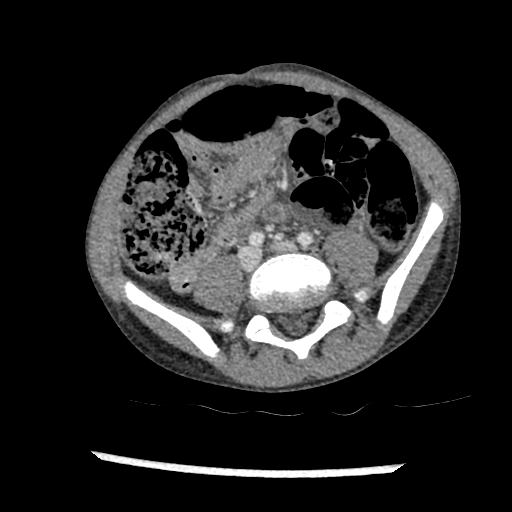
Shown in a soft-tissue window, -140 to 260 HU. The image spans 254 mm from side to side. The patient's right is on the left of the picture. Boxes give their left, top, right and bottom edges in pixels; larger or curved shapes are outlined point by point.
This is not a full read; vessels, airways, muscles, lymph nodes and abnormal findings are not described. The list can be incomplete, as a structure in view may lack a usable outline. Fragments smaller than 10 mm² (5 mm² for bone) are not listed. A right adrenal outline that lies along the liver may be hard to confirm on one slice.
CT, axial slice, male, 9 years old, IV contrast given.
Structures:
- Small intestine: outline (267, 83) (294, 84) (348, 96) (387, 125) (390, 137) (373, 143) (364, 159) (367, 180) (364, 225) (367, 237) (351, 227) (357, 206) (343, 183) (329, 174) (309, 175) (295, 183) (287, 193) (286, 207) (293, 220) (291, 223) (269, 222) (261, 230) (254, 229) (243, 244) (212, 257) (201, 268) (192, 291) (181, 296) (170, 288) (167, 279) (207, 246) (210, 224) (204, 205) (192, 188) (190, 164) (176, 134) (183, 131) (204, 142) (231, 143) (268, 131) (275, 124) (279, 112) (272, 96) (260, 86)
- Large intestine: outline (230, 85) (261, 88) (275, 104) (276, 119) (265, 131) (234, 141) (207, 141) (183, 129) (175, 134) (187, 162) (191, 190) (207, 221) (207, 241) (199, 252) (165, 277) (149, 279) (137, 275) (122, 261) (115, 238) (117, 203) (130, 160) (141, 141) (155, 128) (167, 120) (179, 118) (207, 94); outline (316, 176) (328, 176) (336, 179) (351, 197) (356, 209) (351, 223) (344, 229) (332, 232) (309, 229) (304, 227) (291, 213) (288, 207) (288, 197) (292, 188) (301, 181); outline (385, 140) (394, 142) (408, 157) (420, 196) (420, 211) (413, 231) (397, 253) (383, 250) (373, 240) (366, 226) (369, 190) (366, 157) (376, 143)
- Skeleton: outline (128, 282) (154, 301) (198, 324) (207, 333) (216, 346) (217, 351) (215, 355) (207, 355) (175, 326) (158, 315) (133, 303) (126, 295) (125, 285); left=222, top=322, right=231, bottom=330; outline (333, 300) (340, 302) (349, 310) (349, 315) (346, 321) (332, 328) (313, 343) (310, 346) (307, 355) (303, 358) (300, 358) (289, 348) (263, 341) (255, 341) (246, 335) (246, 328) (251, 319) (260, 315) (267, 320) (269, 329) (274, 336) (287, 342) (303, 338) (313, 333) (318, 328) (324, 319) (325, 305); outline (289, 253) (311, 256) (322, 262) (329, 271) (328, 282) (323, 288) (315, 290) (309, 285) (296, 296) (287, 292) (274, 291) (264, 297) (255, 297) (250, 291) (250, 283) (254, 272) (268, 260); left=356, top=292, right=362, bottom=299; outline (432, 203) (437, 204) (441, 209) (443, 214) (442, 219) (411, 266) (399, 291) (393, 314) (385, 323) (383, 323) (378, 318) (378, 313) (382, 301) (382, 293) (386, 283) (412, 248)
- Outer skin contour: outline (276, 63) (300, 64) (332, 74) (427, 134) (445, 154) (455, 172) (459, 188) (460, 232) (455, 270) (445, 296) (428, 321) (404, 343) (343, 379) (296, 391) (258, 392) (185, 377) (162, 367) (137, 349) (113, 320) (94, 286) (86, 261) (85, 238) (92, 204) (106, 172) (167, 99) (186, 86) (207, 78) (241, 74)